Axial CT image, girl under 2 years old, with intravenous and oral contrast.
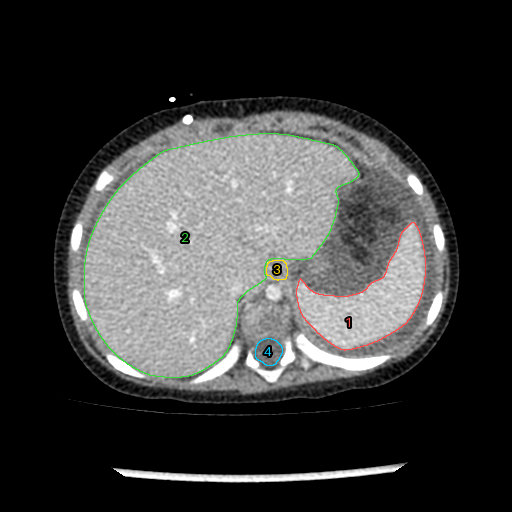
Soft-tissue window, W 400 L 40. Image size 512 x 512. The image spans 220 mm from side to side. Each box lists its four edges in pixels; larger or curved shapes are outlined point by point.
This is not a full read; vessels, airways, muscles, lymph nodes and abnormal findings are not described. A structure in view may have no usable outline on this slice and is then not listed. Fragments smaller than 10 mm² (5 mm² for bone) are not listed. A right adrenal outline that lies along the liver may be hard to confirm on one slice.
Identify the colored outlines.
1: spleen
2: liver
3: esophagus
4: spinal canal
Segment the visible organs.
Liver: outline (258, 133) (288, 134) (333, 144) (342, 150) (359, 174) (336, 189) (338, 204) (331, 229) (311, 258) (272, 258) (266, 262) (266, 278) (237, 302) (235, 330) (221, 358) (188, 376) (164, 377) (139, 371) (107, 346) (86, 308) (84, 262) (94, 226) (117, 189) (160, 152) (207, 140)
Spinal canal: left=255, top=338, right=282, bottom=365
Esophagus: left=266, top=260, right=287, bottom=280
Spleen: outline (411, 222) (419, 230) (425, 256) (423, 289) (411, 317) (395, 331) (367, 345) (345, 350) (334, 346) (302, 316) (296, 297) (299, 279) (319, 294) (347, 296) (361, 292) (384, 275) (401, 232)
Skeleton: left=73, top=226, right=81, bottom=246; left=74, top=293, right=85, bottom=316; left=96, top=172, right=112, bottom=189; left=107, top=355, right=142, bottom=377; outline (234, 346) (237, 347) (237, 357) (231, 366) (221, 374) (211, 379) (207, 379) (200, 382) (194, 381) (224, 359); outline (288, 348) (293, 353) (294, 358) (283, 367) (275, 381) (268, 381) (246, 362) (248, 354) (250, 353) (258, 363) (259, 369) (266, 371) (277, 370) (282, 367) (281, 362); outline (301, 334) (320, 350) (344, 358) (365, 358) (376, 356) (388, 357) (381, 363) (367, 369) (348, 370) (336, 365) (323, 363) (321, 361) (312, 359) (308, 356) (298, 346) (296, 340) (298, 336); left=408, top=176, right=421, bottom=192; left=429, top=296, right=440, bottom=320; left=434, top=227, right=442, bottom=247
Outer skin contour: outline (268, 97) (311, 99) (358, 112) (397, 137) (423, 165) (445, 201) (457, 243) (457, 292) (445, 328) (427, 354) (394, 379) (322, 397) (301, 396) (253, 403) (196, 403) (173, 398) (139, 397) (111, 387) (100, 380) (74, 350) (56, 300) (54, 246) (60, 217) (72, 187) (105, 144) (151, 114) (205, 102) (226, 104)